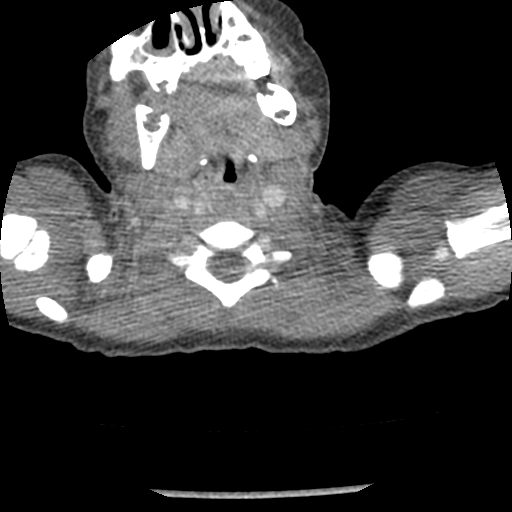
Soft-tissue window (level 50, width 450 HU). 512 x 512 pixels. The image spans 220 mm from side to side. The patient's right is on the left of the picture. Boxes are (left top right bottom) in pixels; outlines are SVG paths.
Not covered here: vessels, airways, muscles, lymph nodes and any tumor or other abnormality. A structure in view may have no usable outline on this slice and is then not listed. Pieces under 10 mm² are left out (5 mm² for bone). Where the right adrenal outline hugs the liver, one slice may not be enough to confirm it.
Axial CT, 3 y, girl, with intravenous and oral contrast.
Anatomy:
[{"structure": "spinal canal", "location": ["outline M220 249L234 250L245 259L246 270L242 277L234 281L228 282L217 278L211 273L207 264L208 260L212 254Z"]},
{"structure": "skeleton", "location": ["outline M7 214H17L33 218L37 226L35 229L44 230L47 233L49 237L48 257L40 267L29 271L25 269L21 270L16 268L12 258L7 259L1 255L2 221Z", "(36 297 66 321)", "outline M97 254L110 256L111 266L108 274L103 279L98 282H94L90 279L86 267L89 259Z", "outline M223 2L232 3L258 32L276 69L271 66L266 75L248 79L243 76L244 68L230 55L216 53L206 62L199 61L188 71L182 72L175 89L170 93L165 87L168 82L166 80L156 84L159 89L156 91L140 69L128 71L118 81L112 78L111 49L114 43L128 35L137 37L149 32V38L141 48L147 54L159 57H168L176 51L174 37L178 48L187 56L198 54L203 47L201 27L206 45L210 48L214 46L222 32L219 5Z", "outline M138 104H142L152 109L149 113L146 114V119L142 123L144 128L149 132H154L159 129V122L161 120L160 117L163 114H166L169 117L167 129L158 145L155 162L149 169L143 167L141 163V150L138 139L135 114V108Z", "outline M199 245L204 246L212 252L206 259L205 268L217 280L226 284H231L240 280L249 271L252 272L258 268L266 270L269 273V277L263 283L247 291L233 305L225 306L211 291L186 276V264L181 266L172 260V258L176 256H191L197 249L196 246Z", "outline M221 221H234L251 230L253 234L244 242L235 247H214L206 242L199 234L200 232L210 226Z", "(243 243 266 267)", "outline M268 83L277 84L285 88L294 99L296 103V115L292 123L284 125L278 123L270 117L265 116L262 113L258 105L256 95L258 93L264 96L272 95L274 92L268 88Z", "(272 251 290 261)", "outline M387 252L398 257L401 263V269L399 272L401 280L397 285L392 287H385L378 283L368 268V262L373 255Z", "outline M429 279H435L443 286V294L440 297L427 303L418 304L414 306L410 305L408 301L414 289L420 282Z", "(434 247 449 260)", "outline M504 203L507 208L505 220L508 221L506 224L509 229L508 239L481 247L463 257H457L448 241L446 222H457L472 218L489 208L500 206Z"]},
{"structure": "outer skin contour", "location": ["outline M223 0L288 1L319 57L329 88V127L316 184L321 195L332 204L342 208L355 206L390 175L425 162L481 165L494 172L510 204L511 282L507 297L485 309L428 323L372 347L315 354L238 349L145 357L107 356L31 333L10 319L1 304V205L18 168L30 158L43 154L77 156L82 153L87 74L92 62L106 48L135 32L161 34L212 1Z"]}]